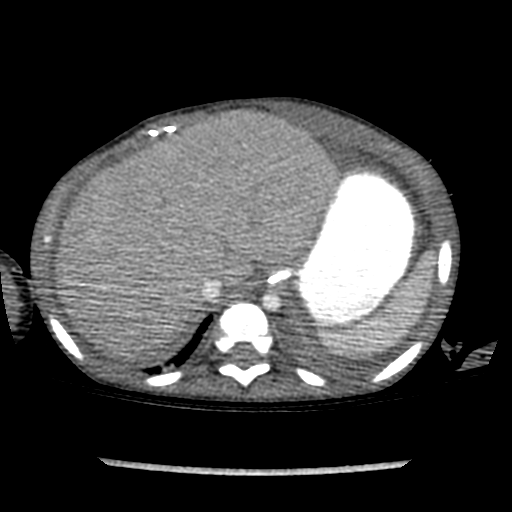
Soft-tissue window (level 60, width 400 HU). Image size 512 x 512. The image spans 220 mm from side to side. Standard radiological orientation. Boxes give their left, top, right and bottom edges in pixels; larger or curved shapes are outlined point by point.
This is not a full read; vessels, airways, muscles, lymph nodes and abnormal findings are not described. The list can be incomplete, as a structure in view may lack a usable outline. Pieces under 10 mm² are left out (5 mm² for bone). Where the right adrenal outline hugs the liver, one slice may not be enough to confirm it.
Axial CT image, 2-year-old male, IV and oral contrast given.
Anatomy:
The liver is at outline (240, 108) (272, 112) (299, 125) (323, 146) (339, 168) (327, 202) (303, 249) (291, 265) (261, 269) (235, 285) (229, 286) (215, 277) (209, 278) (199, 290) (199, 309) (166, 346) (138, 362) (121, 363) (109, 359) (94, 350) (74, 330) (56, 292) (54, 256) (70, 203) (100, 171) (198, 120). Right lung at outline (196, 337) (197, 340) (194, 347) (184, 359) (178, 361) (177, 358) (182, 353) (183, 350). Spinal canal at left=232, top=342, right=257, bottom=368. Esophagus at left=265, top=266, right=294, bottom=284. Stomach at outline (359, 167) (384, 171) (407, 190) (418, 210) (421, 224) (417, 253) (394, 292) (374, 312) (345, 324) (316, 323) (301, 309) (292, 278) (339, 179) (346, 170). Spleen: outline (430, 247) (436, 251) (436, 268) (430, 296) (420, 319) (403, 340) (381, 353) (364, 357) (337, 354) (320, 344) (314, 330) (317, 325) (350, 325) (376, 313) (393, 296) (420, 255). The skeleton is at outline (52, 319) (56, 320) (71, 338) (81, 354) (80, 358) (71, 353) (57, 337) (51, 323); left=147, top=372, right=180, bottom=385; left=216, top=303, right=271, bottom=353; outline (264, 363) (266, 363) (269, 366) (268, 370) (256, 375) (245, 385) (233, 376) (223, 374) (219, 370) (222, 366) (228, 364) (233, 364) (241, 370) (246, 370) (257, 364); left=297, top=369, right=323, bottom=385; outline (417, 343) (420, 343) (418, 352) (404, 367) (386, 378) (374, 381) (375, 377) (378, 374); left=438, top=242, right=451, bottom=283. Outer skin contour at outline (262, 96) (314, 100) (382, 128) (416, 150) (435, 169) (447, 189) (459, 228) (459, 269) (455, 290) (437, 336) (398, 383) (371, 397) (347, 400) (161, 399) (137, 395) (85, 378) (57, 345) (37, 309) (33, 311) (24, 337) (19, 341) (15, 339) (4, 300) (1, 251) (12, 258) (26, 276) (30, 273) (28, 246) (40, 208) (52, 187) (79, 160) (135, 124) (157, 114) (206, 102).